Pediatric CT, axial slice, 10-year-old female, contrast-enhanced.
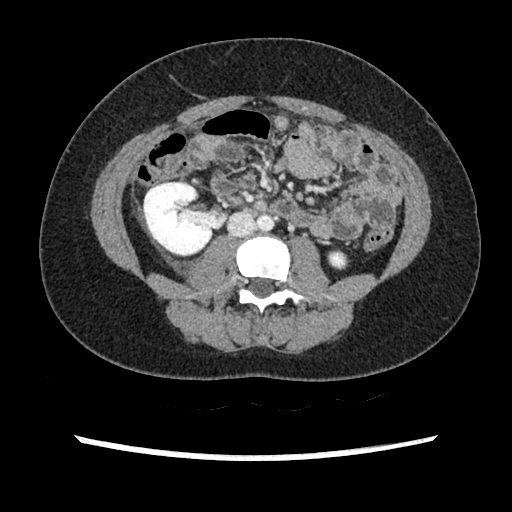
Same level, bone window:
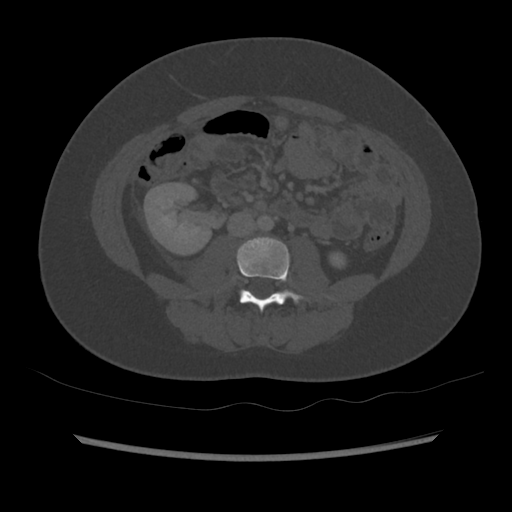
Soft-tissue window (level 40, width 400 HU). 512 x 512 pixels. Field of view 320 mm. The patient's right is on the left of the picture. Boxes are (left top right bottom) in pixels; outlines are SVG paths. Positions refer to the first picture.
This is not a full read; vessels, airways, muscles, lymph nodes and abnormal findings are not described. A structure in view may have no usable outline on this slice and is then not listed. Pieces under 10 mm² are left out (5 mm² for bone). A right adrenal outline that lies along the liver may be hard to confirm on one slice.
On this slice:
Duodenum: (226 196 244 205)
Small intestine: outline M237 107L259 110L268 116L283 114L290 123L284 129L279 130L273 127L265 141L239 135L235 139L246 149L242 159L234 163L219 161L203 169H196L187 154V147L195 127L207 117Z; outline M216 168H219L230 179L238 178L249 170L254 171L258 176V184L254 189H243L220 198L214 193L208 180L210 175Z; outline M302 120L311 124H328L338 130L353 128L393 164L402 188L394 225L376 228L365 224L355 239H324L266 211L281 197L292 198L305 210L322 208L345 187L362 177L356 169L344 164L338 165L323 179H300L292 175L284 167L282 146L289 132L294 131Z
Large intestine: (135 129 192 187); (363 228 395 252)
Right kidney: outline M173 181L186 183L197 191L194 200L179 206L178 214L185 220L212 232L210 239L201 250L187 256L177 255L163 248L150 232L144 216L143 200L146 192L155 185Z
Left kidney: (326 248 348 271)
Bones: (236 237 289 281); outline M243 289L248 290L253 295L261 299L266 298L273 293L281 292L284 290L291 291L302 297L296 302L289 296L285 299L282 304L272 302L267 304L261 311L258 306L254 303L240 302V291Z
Skin surface: outline M241 38L312 40L367 61L417 101L441 129L461 161L473 190L479 223L481 255L477 280L456 323L435 345L416 358L380 373L336 381H294L271 377L174 379L135 372L99 357L79 343L54 313L40 271V226L54 172L78 127L116 86L150 62L189 46Z